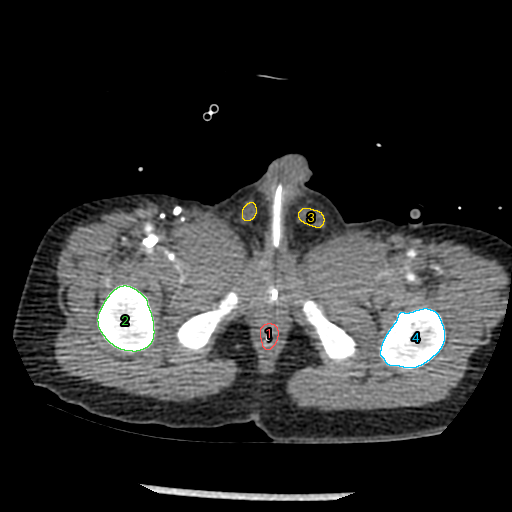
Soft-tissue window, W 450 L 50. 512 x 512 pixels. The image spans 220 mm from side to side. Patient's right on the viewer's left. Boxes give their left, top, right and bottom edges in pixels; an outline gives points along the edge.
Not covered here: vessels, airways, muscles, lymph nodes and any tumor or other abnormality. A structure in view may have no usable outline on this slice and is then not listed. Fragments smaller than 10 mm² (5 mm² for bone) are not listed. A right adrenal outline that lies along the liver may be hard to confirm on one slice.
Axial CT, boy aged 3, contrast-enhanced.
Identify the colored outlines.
1: rectum
2: upper right femur
3: gonads
4: upper left femur
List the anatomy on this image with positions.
- Rectum: left=260, top=323, right=278, bottom=349
- Gonads: left=242, top=202, right=256, bottom=220; left=298, top=208, right=324, bottom=227
- Upper right femur: outline (123, 285) (136, 289) (146, 298) (153, 320) (154, 333) (151, 343) (147, 347) (136, 351) (124, 350) (114, 346) (105, 338) (98, 327) (98, 313) (104, 301) (114, 289)
- Upper left femur: outline (423, 308) (435, 311) (441, 320) (444, 329) (444, 341) (441, 348) (429, 360) (416, 367) (387, 364) (380, 355) (381, 345) (398, 314)
- Remaining bones: outline (231, 292) (236, 295) (237, 302) (234, 307) (220, 318) (210, 334) (207, 342) (196, 350) (183, 345) (177, 335) (179, 329) (191, 318) (209, 311) (217, 310) (222, 301); outline (307, 301) (313, 302) (329, 322) (341, 329) (352, 339) (354, 343) (354, 351) (351, 355) (338, 360) (330, 357) (326, 353) (316, 327) (309, 321) (303, 309) (304, 303)
- Body surface (skin): outline (287, 156) (301, 159) (317, 189) (338, 210) (354, 220) (419, 218) (467, 226) (510, 242) (507, 300) (510, 300) (510, 305) (479, 379) (446, 425) (430, 435) (412, 439) (288, 443) (272, 439) (246, 425) (176, 429) (116, 421) (63, 401) (34, 379) (16, 342) (15, 320) (36, 250) (57, 219) (82, 204) (132, 194) (162, 194) (203, 202) (219, 200) (249, 184) (274, 162)